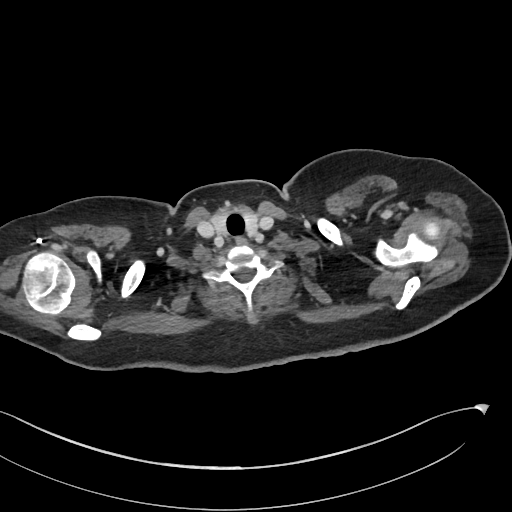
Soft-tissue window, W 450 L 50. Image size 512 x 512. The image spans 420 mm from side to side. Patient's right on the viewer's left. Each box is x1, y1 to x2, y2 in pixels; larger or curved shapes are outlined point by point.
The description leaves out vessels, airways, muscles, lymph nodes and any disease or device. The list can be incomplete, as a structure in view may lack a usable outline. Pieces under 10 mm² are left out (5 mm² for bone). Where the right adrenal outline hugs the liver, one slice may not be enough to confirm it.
Axial CT, 15 y, boy, contrast given.
Anatomy:
[{"structure": "vertebral canal", "location": ["outline [242, 268, 249, 268, 255, 271, 254, 276, 246, 283, 242, 283, 236, 280, 233, 276, 234, 271]"]},
{"structure": "esophagus", "location": ["x1=235 y1=237 x2=248 y2=245"]},
{"structure": "bone", "location": ["outline [39, 254, 52, 254, 63, 260, 69, 267, 75, 281, 69, 295, 69, 303, 57, 313, 42, 312, 35, 309, 24, 293, 23, 283, 26, 268, 29, 261]", "outline [78, 324, 84, 324, 98, 330, 100, 332, 99, 336, 95, 339, 76, 339, 71, 337, 68, 334, 69, 330, 73, 326]", "outline [89, 252, 94, 252, 99, 259, 100, 277, 98, 277, 93, 267, 88, 261, 87, 255]", "outline [136, 261, 140, 261, 143, 264, 143, 275, 136, 288, 130, 294, 123, 297, 121, 291, 125, 275, 130, 267]", "outline [255, 255, 259, 257, 260, 263, 267, 270, 275, 266, 277, 267, 268, 277, 262, 278, 254, 286, 250, 296, 250, 306, 244, 293, 229, 281, 217, 281, 210, 277, 205, 277, 205, 275, 218, 277, 227, 269, 225, 263, 229, 261, 237, 265, 236, 268, 229, 272, 230, 275, 237, 282, 241, 284, 246, 284, 254, 278, 257, 273, 257, 268, 250, 267, 244, 264, 250, 262]", "outline [239, 246, 247, 246, 253, 252, 250, 254, 240, 253, 230, 259, 228, 257, 229, 252, 233, 248]", "outline [322, 218, 333, 224, 338, 229, 341, 244, 333, 242, 319, 230, 318, 221]", "outline [410, 234, 414, 234, 419, 240, 425, 244, 434, 247, 437, 251, 436, 255, 429, 261, 411, 261, 402, 265, 387, 265, 382, 263, 376, 255, 378, 243, 381, 240, 392, 248, 401, 249, 406, 246]", "outline [415, 276, 420, 281, 419, 287, 414, 292, 405, 306, 402, 308, 396, 307, 396, 305, 402, 297, 406, 282]", "x1=427 y1=224 x2=436 y2=235"]},
{"structure": "body surface (skin)", "location": ["outline [354, 148, 439, 160, 459, 170, 485, 191, 500, 207, 510, 229, 510, 266, 499, 282, 476, 301, 410, 337, 341, 355, 299, 359, 229, 373, 185, 372, 157, 367, 111, 371, 89, 369, 0, 332, 1, 224, 93, 196, 129, 196, 173, 203, 196, 188, 226, 180, 247, 178, 279, 185, 321, 156]"]}]